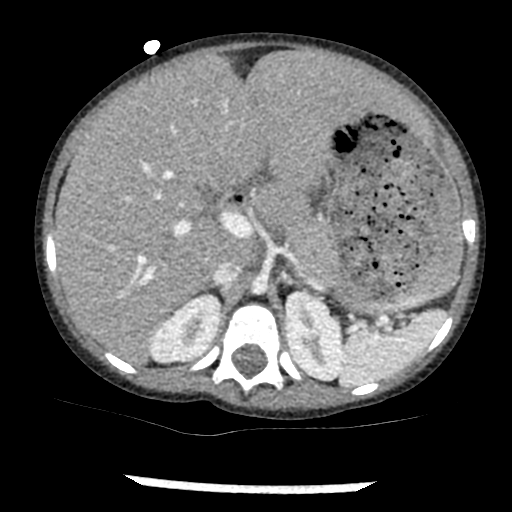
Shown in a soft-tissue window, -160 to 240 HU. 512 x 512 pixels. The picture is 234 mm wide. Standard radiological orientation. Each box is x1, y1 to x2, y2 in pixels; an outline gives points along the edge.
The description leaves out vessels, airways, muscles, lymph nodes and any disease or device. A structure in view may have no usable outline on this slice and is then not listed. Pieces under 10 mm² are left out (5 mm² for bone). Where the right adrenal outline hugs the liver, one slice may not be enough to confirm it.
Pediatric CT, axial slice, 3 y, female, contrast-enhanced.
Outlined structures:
[{"structure": "liver", "location": ["outline [279, 50, 322, 54, 383, 78, 408, 95, 426, 113, 436, 131, 436, 144, 433, 145, 408, 120, 378, 105, 364, 105, 338, 118, 328, 127, 323, 139, 326, 172, 311, 189, 313, 210, 291, 222, 280, 242, 263, 225, 245, 189, 223, 191, 215, 206, 219, 223, 234, 238, 258, 240, 264, 248, 262, 257, 252, 268, 225, 283, 211, 281, 204, 284, 161, 318, 149, 333, 148, 363, 133, 364, 109, 351, 86, 332, 72, 312, 62, 288, 55, 211, 72, 158, 106, 106, 150, 76, 191, 58, 219, 53, 243, 82, 260, 57]"], "area": "123.2 cm²"},
{"structure": "spleen", "location": ["outline [438, 308, 445, 312, 445, 317, 429, 343, 412, 361, 375, 381, 347, 387, 340, 385, 338, 380, 344, 344, 350, 335, 358, 330, 375, 332, 396, 330, 417, 314]"], "area": "9.3 cm²"},
{"structure": "stomach", "location": ["outline [365, 108, 382, 110, 416, 130, 446, 168, 460, 203, 458, 219, 462, 254, 453, 287, 429, 302, 379, 315, 354, 314, 334, 300, 336, 252, 326, 218, 334, 179, 326, 152, 328, 134, 340, 120]"], "area": "47.9 cm²"},
{"structure": "pancreas", "location": ["x1=286 y1=217 x2=334 y2=287"], "area": "4.9 cm²"},
{"structure": "duodenum", "location": ["x1=219 y1=190 x2=247 y2=212"], "area": "1.1 cm²"},
{"structure": "left adrenal gland", "location": ["x1=276 y1=270 x2=302 y2=288"]},
{"structure": "right kidney", "location": ["outline [202, 294, 217, 297, 221, 308, 219, 325, 208, 349, 190, 361, 161, 364, 154, 360, 150, 352, 150, 342, 158, 325, 173, 315, 186, 302]"], "area": "7.3 cm²"},
{"structure": "left kidney", "location": ["outline [297, 290, 321, 300, 339, 325, 342, 337, 341, 363, 337, 376, 332, 380, 323, 381, 312, 377, 298, 366, 290, 354, 285, 330, 285, 302, 287, 296]"], "area": "8.4 cm²"},
{"structure": "bones", "location": ["x1=46 y1=236 x2=56 y2=270", "x1=106 y1=353 x2=134 y2=372", "x1=192 y1=347 x2=218 y2=369", "outline [252, 305, 265, 308, 275, 322, 279, 343, 276, 359, 278, 371, 282, 378, 279, 388, 273, 383, 260, 382, 246, 390, 232, 377, 224, 378, 218, 382, 213, 379, 221, 362, 224, 350, 223, 340, 230, 321, 240, 308] with a hole [246, 342, 257, 343, 266, 353, 268, 360, 266, 367, 249, 380, 237, 371, 230, 359, 231, 353]", "x1=280 y1=352 x2=299 y2=379", "x1=352 y1=383 x2=377 y2=394", "x1=429 y1=318 x2=451 y2=349", "x1=462 y1=220 x2=474 y2=242"]},
{"structure": "skin surface", "location": ["outline [244, 32, 324, 38, 354, 46, 387, 61, 412, 79, 437, 105, 458, 134, 475, 168, 485, 212, 485, 257, 475, 305, 461, 335, 442, 362, 419, 383, 384, 401, 328, 417, 276, 421, 235, 414, 205, 403, 145, 398, 110, 383, 89, 368, 62, 338, 46, 307, 34, 249, 36, 203, 46, 164, 65, 128, 94, 96, 151, 54, 167, 46, 200, 38]"]}]